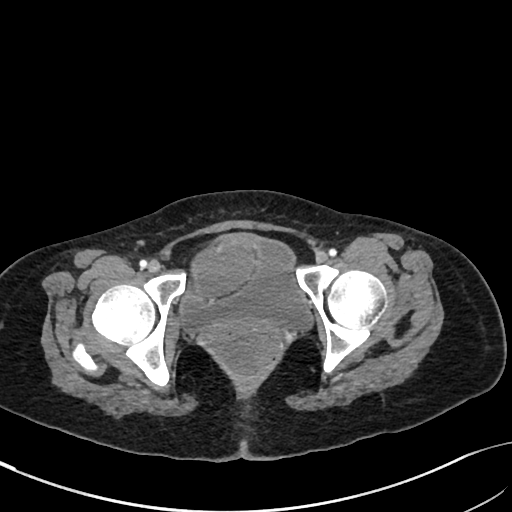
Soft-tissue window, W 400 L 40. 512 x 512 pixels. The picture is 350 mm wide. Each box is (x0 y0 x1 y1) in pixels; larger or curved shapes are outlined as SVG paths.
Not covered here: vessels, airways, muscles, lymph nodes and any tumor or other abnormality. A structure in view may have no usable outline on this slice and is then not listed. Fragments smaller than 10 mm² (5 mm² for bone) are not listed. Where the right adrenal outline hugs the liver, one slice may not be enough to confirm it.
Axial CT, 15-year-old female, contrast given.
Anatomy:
Right femoral head: outline M79 343L84 345L85 351L98 367L97 369L88 370L80 365L72 357V352L76 345Z; outline M124 284L134 286L144 292L151 300L154 308V321L150 331L143 339L131 345L113 341L100 333L92 323V313L100 296L109 288Z; 15.7 cm². Urinary bladder: outline M229 232H248L273 239L293 252L295 281L313 319L308 330L294 333L253 316L222 321L194 333L182 328L179 306L183 296L189 293L209 300L226 298L240 289L256 270L258 254L251 245L212 244L215 238Z; 31.7 cm². Large intestine: outline M236 244L248 245L255 250L257 262L248 279L237 289L224 295L201 296L191 292L188 289V282L193 257L208 245L220 248Z; 13.6 cm². The rectum is at outline M241 322H251L265 326L283 342L281 351L272 365L262 373L250 378L241 377L231 371L208 346V341L217 331Z; 14.0 cm². Left femoral head: outline M352 270L364 271L377 277L383 284L387 295V305L382 315L373 324L361 329L342 325L332 316L328 308V294L332 285L342 274Z; 13.0 cm². Other bones: outline M182 273L185 274L184 290L171 300L166 316L162 349L169 378L161 386L154 383L126 352L130 346L140 342L149 335L156 328L161 317L158 305L144 289V285L151 279L161 275Z; outline M320 265H327L338 271L337 275L321 291L323 297L322 307L327 319L332 324L338 323L346 328L355 330L366 328L369 332L364 341L345 355L328 372L324 369L327 348L324 323L311 297L300 287L296 276L298 269Z. Skin surface at outline M230 190L290 194L341 212L397 222L456 248L479 271L501 314L508 351L496 383L485 392L414 427L374 435L334 449L273 461L236 459L217 463L128 453L0 408L1 270L39 248L112 228L189 196Z.